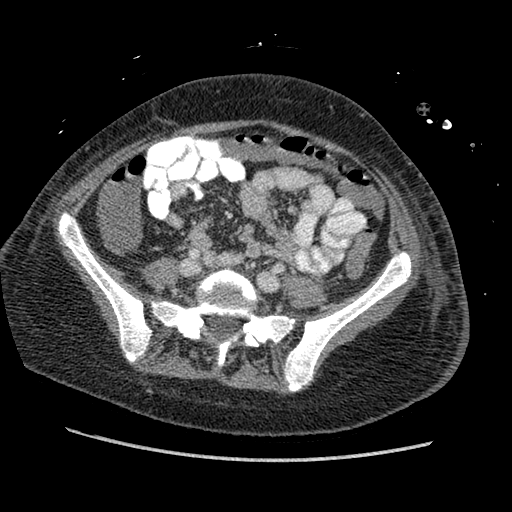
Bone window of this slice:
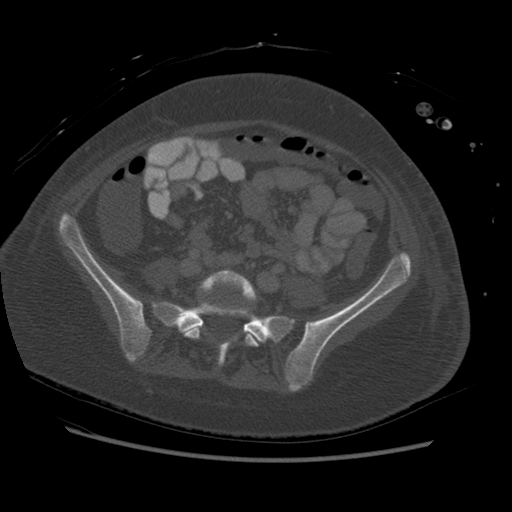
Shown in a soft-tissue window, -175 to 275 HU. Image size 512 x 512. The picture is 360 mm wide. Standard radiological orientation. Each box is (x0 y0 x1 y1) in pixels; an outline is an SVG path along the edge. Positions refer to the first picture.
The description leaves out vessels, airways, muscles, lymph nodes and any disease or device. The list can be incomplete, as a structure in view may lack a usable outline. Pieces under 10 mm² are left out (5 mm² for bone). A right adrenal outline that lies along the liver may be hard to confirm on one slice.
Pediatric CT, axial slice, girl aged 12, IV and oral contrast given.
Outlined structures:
Large intestine: outline M141 153L145 159L141 175L142 237L134 253L126 256L117 255L108 251L101 242L96 218L98 194L105 179L117 166L126 159Z; outline M244 130L302 136L356 162L373 178L383 193L385 205L359 278L351 279L347 275L346 261L353 240L368 226L364 211L337 192L333 178L327 173L276 162L240 160L226 155L220 142L228 134Z. Small intestine: outline M185 136L217 139L221 153L230 160L239 161L248 177L263 166L292 167L320 173L327 178L335 197L349 202L363 214L365 226L352 239L342 261L319 277L268 256L211 265L192 242V232L206 221L209 224L208 238L216 248L236 251L243 248L238 237L246 221L237 185L225 178L214 179L205 184L207 195L202 202L197 203L189 197L174 202L171 208L183 220L181 229L153 217L147 206L143 175L148 150L156 144Z. Skeleton at outline M65 213L75 221L84 243L105 272L143 305L144 322L151 331L143 352L133 361L127 358L126 352L120 346V328L110 301L65 243L60 233L59 222Z; outline M153 302H168L185 309L197 307L201 303L207 302L210 305L215 304L223 308H246L249 314L259 318L285 316L294 321L291 328L278 341L268 338L263 342L259 341L258 345L254 346L246 344L245 341L246 334L243 330V325L250 320L248 316L238 313L230 314L228 312L223 314L217 312L201 313L199 316L203 324L199 329V337L191 338L185 336L175 325H166L154 313Z; outline M224 269H228L239 274L248 280L255 292V299L248 300L242 295V290L239 287L229 282H215L208 292L204 291L200 287L201 283L207 277L211 274Z; (218 341 230 365); outline M402 252L410 259V273L406 280L341 327L319 353L311 378L296 390H291L286 378L287 359L301 341L306 322L331 315L363 295L379 279L391 260Z. Outer skin contour: outline M251 73L301 78L330 88L366 110L422 174L435 194L453 236L469 314V335L461 361L448 381L430 396L357 429L325 435L264 438L224 435L163 423L38 375L24 362L12 332L1 294V243L15 229L61 165L110 123L167 90L201 78Z.